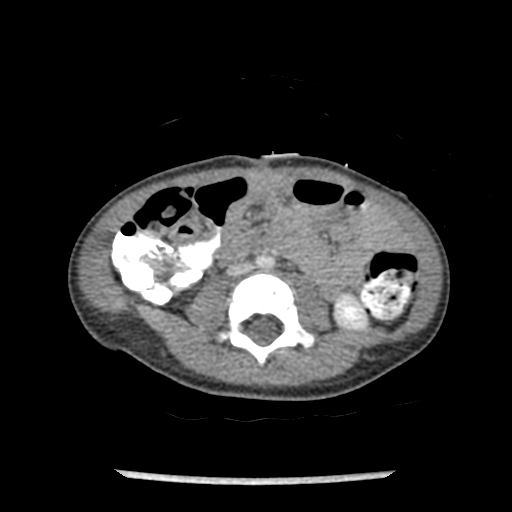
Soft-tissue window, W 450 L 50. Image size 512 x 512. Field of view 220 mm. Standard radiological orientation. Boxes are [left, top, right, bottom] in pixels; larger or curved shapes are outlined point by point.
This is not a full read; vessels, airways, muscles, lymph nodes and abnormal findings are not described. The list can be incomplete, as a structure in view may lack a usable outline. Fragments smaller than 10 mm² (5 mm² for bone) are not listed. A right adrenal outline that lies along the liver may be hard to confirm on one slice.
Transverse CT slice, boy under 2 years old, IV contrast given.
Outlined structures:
Large intestine at outline 128,220 133,221 142,234 172,244 175,248 175,264 182,269 201,270 203,272 201,280 179,291 161,306 146,300 140,291 126,287 122,283 119,269 112,263 111,252 112,242 119,227; outline 378,250 411,252 419,260 419,278 413,299 401,318 387,324 380,323 371,317 360,298 363,284 362,268 369,257. Small intestine at outline 233,174 275,179 312,176 358,186 394,216 416,244 417,251 393,247 375,249 361,264 358,292 342,289 329,301 293,258 278,252 253,252 236,259 216,256 213,264 205,269 180,266 176,263 173,243 141,232 129,216 149,193 158,188. Left kidney: [334, 292, 368, 331]. Bones: outline 256,274 270,274 287,284 292,292 298,323 313,337 310,345 306,347 299,341 293,346 278,347 260,363 247,349 235,346 229,338 223,340 220,338 222,332 230,330 229,308 236,286 with a hole 254,312 272,313 284,323 283,333 268,346 258,346 239,331 238,324. The skin surface is at outline 277,153 334,162 384,184 407,197 432,225 447,259 449,293 441,324 422,350 377,379 341,395 311,401 265,401 213,395 192,389 103,345 88,332 72,303 68,270 79,235 100,208 125,189 185,164 220,156.